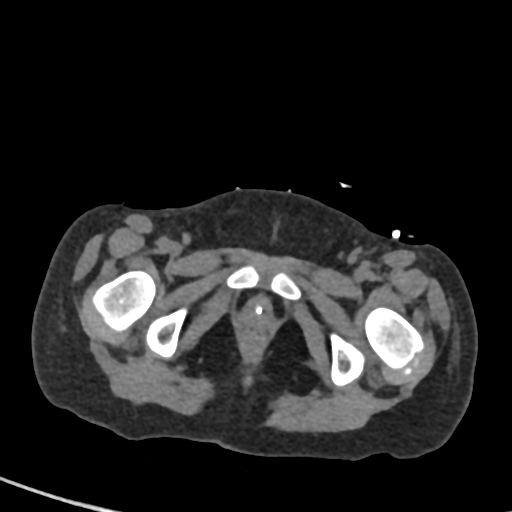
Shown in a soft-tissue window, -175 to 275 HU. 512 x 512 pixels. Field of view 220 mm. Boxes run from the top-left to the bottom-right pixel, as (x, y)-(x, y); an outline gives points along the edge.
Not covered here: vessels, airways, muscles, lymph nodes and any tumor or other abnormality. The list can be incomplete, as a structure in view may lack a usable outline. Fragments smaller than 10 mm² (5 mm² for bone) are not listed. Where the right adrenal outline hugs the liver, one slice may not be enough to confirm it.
Axial CT image, 3-year-old female.
On this slice:
Urinary bladder: (244, 295)-(273, 317)
Rectum: (242, 319)-(268, 349)
Right proximal femur: outline (134, 270) (144, 271) (151, 276) (156, 288) (155, 297) (144, 315) (124, 331) (116, 333) (105, 323) (94, 307) (93, 297) (95, 292) (104, 284) (126, 272)
Left proximal femur: outline (377, 307) (394, 310) (421, 336) (424, 345) (423, 353) (418, 364) (409, 374) (399, 373) (389, 367) (368, 343) (364, 322) (370, 311)
Other bones: (146, 309)-(185, 357); (227, 267)-(258, 288); (271, 273)-(300, 299); (331, 334)-(363, 385)
Outer skin contour: outline (246, 188) (282, 190) (307, 196) (374, 230) (431, 246) (455, 265) (465, 283) (475, 315) (477, 356) (468, 405) (443, 444) (412, 458) (377, 456) (341, 461) (261, 457) (197, 441) (122, 437) (62, 409) (44, 394) (32, 360) (32, 321) (49, 263) (68, 228) (86, 212) (104, 205) (168, 208)